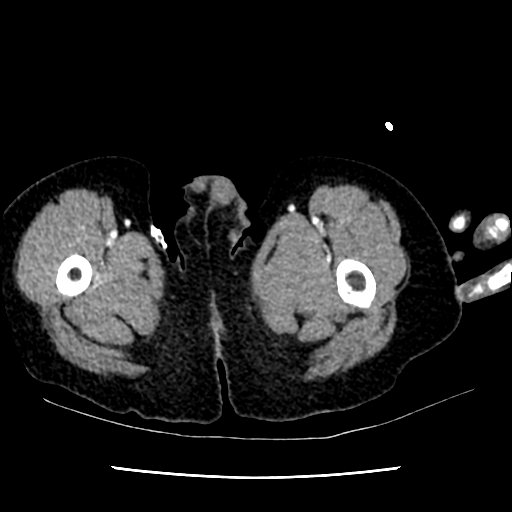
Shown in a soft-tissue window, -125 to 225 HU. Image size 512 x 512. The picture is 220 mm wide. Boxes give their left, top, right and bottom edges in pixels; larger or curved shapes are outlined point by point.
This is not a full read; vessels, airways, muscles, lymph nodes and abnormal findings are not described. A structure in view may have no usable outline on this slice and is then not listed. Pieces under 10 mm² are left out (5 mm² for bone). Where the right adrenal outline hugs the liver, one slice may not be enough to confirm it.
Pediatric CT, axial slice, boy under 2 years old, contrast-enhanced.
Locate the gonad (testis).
Outline (208, 175) (223, 176) (233, 184) (236, 194) (231, 202) (223, 204) (213, 199) (209, 194) (211, 188) (209, 185) (204, 189) (197, 191) (190, 188) (189, 185) (195, 177); 1.6 cm².
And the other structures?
Bones: outline (75, 254) (80, 255) (89, 262) (92, 269) (92, 275) (88, 286) (84, 290) (75, 295) (70, 296) (63, 294) (59, 291) (55, 280) (57, 270) (62, 262) (66, 258); outline (345, 259) (353, 259) (361, 262) (368, 268) (374, 278) (376, 289) (374, 296) (367, 307) (360, 307) (346, 302) (338, 293) (336, 270) (338, 265); left=488, top=265, right=510, bottom=288; left=490, top=219, right=506, bottom=236
Skin surface: outline (102, 156) (127, 158) (145, 170) (151, 196) (151, 223) (162, 234) (167, 254) (172, 260) (178, 253) (174, 227) (185, 197) (179, 187) (193, 176) (222, 174) (229, 177) (247, 204) (250, 224) (244, 233) (259, 240) (264, 234) (260, 206) (278, 172) (299, 158) (333, 156) (363, 162) (398, 180) (447, 231) (459, 265) (468, 274) (484, 270) (501, 254) (477, 243) (470, 236) (469, 226) (488, 216) (509, 220) (510, 243) (503, 251) (510, 254) (511, 259) (510, 287) (475, 301) (454, 329) (413, 361) (391, 387) (378, 397) (350, 409) (295, 421) (260, 421) (228, 413) (201, 425) (162, 423) (107, 411) (45, 383) (28, 368) (1, 306) (4, 298) (0, 271) (4, 216) (1, 212) (41, 178) (75, 162)